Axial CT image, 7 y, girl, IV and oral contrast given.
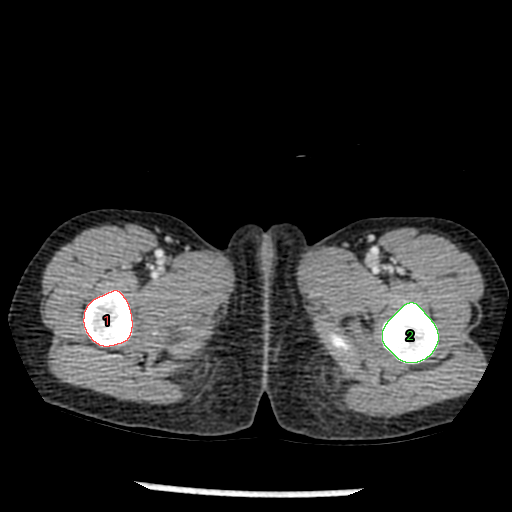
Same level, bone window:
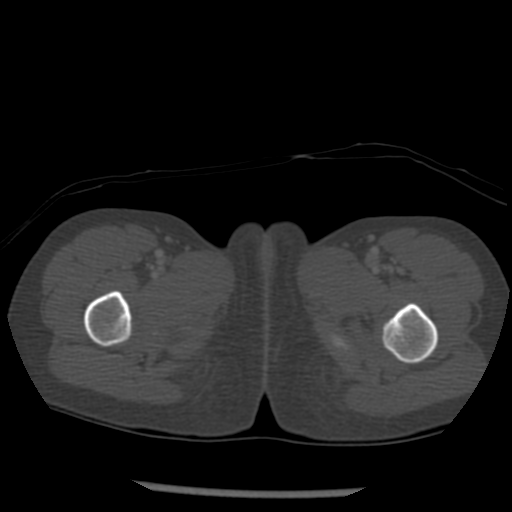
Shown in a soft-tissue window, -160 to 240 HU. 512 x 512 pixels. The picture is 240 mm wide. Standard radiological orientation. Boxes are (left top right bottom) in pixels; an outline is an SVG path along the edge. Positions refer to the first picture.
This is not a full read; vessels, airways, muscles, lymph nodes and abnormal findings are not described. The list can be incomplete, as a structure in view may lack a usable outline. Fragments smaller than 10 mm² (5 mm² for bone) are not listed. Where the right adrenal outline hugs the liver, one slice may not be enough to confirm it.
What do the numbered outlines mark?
1: right proximal femur
2: left proximal femur
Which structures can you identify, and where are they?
- Right proximal femur: (83 290 132 346)
- Left proximal femur: (382 302 438 362)
- Other bones: (333 336 345 347)
- Outer skin contour: outline M99 209L166 214L213 242L226 240L249 225L288 224L311 237H320L368 218H442L463 226L483 243L505 278L510 296L489 359L472 391L451 418L424 431L379 441H327L292 433L268 413H261L241 431L220 436L110 427L61 411L47 401L24 363L10 321L17 285L43 242L69 219Z